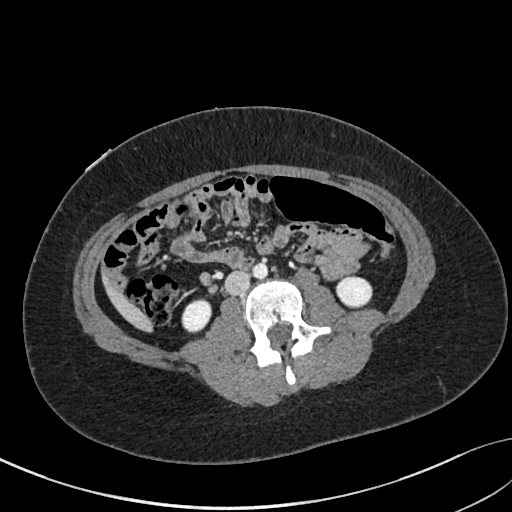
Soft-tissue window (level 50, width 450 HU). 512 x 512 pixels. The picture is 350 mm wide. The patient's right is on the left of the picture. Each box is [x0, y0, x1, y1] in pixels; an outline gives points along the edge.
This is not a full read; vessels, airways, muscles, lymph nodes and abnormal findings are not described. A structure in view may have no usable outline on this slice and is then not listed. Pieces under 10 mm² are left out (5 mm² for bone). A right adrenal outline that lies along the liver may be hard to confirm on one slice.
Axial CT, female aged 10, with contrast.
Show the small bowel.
Outline 250,173 267,180 270,200 262,202 254,197 248,204 251,224 237,227 224,224 220,200 212,197 208,202 212,215 202,226 205,240 195,245 205,251 232,246 243,248 255,258 250,269 235,269 221,262 193,262 173,254 170,246 184,236 192,222 192,217 186,213 175,228 160,230 158,252 148,262 137,260 138,243 132,248 126,260 127,279 122,291 102,276 101,259 107,246 139,217 203,184 228,175 243,178; outline 277,219 294,224 344,228 362,235 370,246 361,259 362,265 358,270 335,279 325,279 318,267 294,258 295,251 307,238 303,233 291,235 286,245 278,248 273,254 263,255 258,252 259,240 264,234 268,236 272,234 272,225.
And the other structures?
- Liver: outline 105,279 123,298 148,320 152,327 152,330 150,332 135,327 118,312 110,300 104,287 103,281
- Large bowel: [124, 272, 180, 326]; outline 273,175 320,180 372,202 384,213 393,228 396,236 393,249 386,257 381,258 382,246 370,241 359,231 339,225 286,219 279,212 270,193 269,179
- Right kidney: [181, 299, 211, 334]
- Left kidney: [336, 276, 373, 308]
- Bone: outline 273,281 287,282 297,289 302,302 300,315 304,322 314,327 328,327 330,331 315,337 309,351 294,357 291,349 299,340 292,339 293,324 280,318 267,329 266,336 270,343 269,346 279,353 281,360 261,367 251,350 256,337 245,317 245,304 253,289 260,284; [286, 366, 295, 384]
- Body surface (skin): outline 230,106 308,110 362,128 425,169 477,220 501,264 510,297 510,322 494,361 464,393 427,415 373,433 272,459 202,466 157,463 103,445 70,427 49,406 28,364 22,304 34,254 54,211 76,180 108,150 164,122